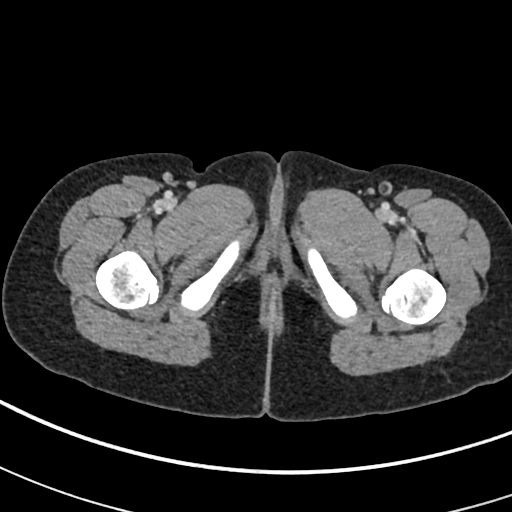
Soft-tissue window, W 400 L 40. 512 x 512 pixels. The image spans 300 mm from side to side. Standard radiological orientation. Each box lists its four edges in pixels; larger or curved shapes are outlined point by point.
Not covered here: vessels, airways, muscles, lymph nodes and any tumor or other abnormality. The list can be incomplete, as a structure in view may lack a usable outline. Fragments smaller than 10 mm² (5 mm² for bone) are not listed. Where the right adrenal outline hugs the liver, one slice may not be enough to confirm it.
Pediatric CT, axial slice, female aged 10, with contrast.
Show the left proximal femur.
Outline (415, 268) (425, 271) (436, 279) (443, 286) (446, 295) (442, 308) (432, 318) (420, 324) (402, 321) (384, 311) (381, 306) (385, 290) (399, 276).
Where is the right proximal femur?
Outline (124, 251) (136, 253) (145, 262) (156, 279) (158, 294) (153, 303) (123, 309) (110, 304) (98, 291) (96, 273) (99, 267) (106, 260).
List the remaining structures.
- Other bones: outline (235, 241) (238, 243) (237, 256) (229, 269) (218, 282) (209, 299) (196, 310) (192, 310) (182, 305) (182, 293) (191, 284) (205, 275) (213, 267) (225, 249); outline (311, 249) (314, 249) (320, 255) (332, 278) (354, 302) (356, 306) (356, 312) (353, 315) (342, 317) (338, 315) (328, 303) (308, 260) (308, 252)
- Skin surface: outline (250, 151) (274, 155) (305, 151) (355, 168) (390, 164) (420, 166) (456, 176) (484, 191) (510, 216) (511, 221) (510, 377) (447, 401) (384, 415) (308, 423) (284, 423) (265, 418) (208, 419) (135, 404) (55, 375) (17, 346) (1, 321) (1, 275) (29, 216) (60, 179) (86, 164) (130, 154) (166, 152) (204, 166) (232, 154)